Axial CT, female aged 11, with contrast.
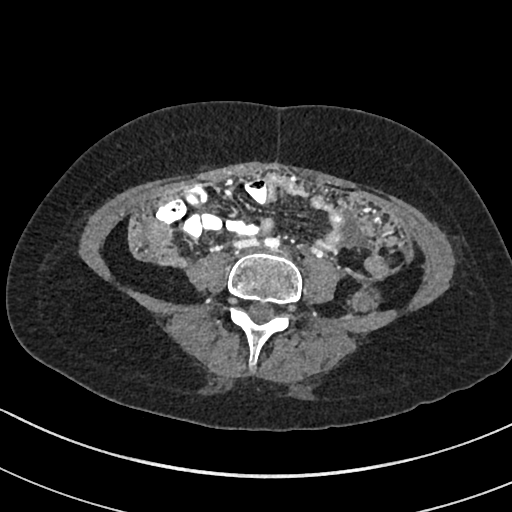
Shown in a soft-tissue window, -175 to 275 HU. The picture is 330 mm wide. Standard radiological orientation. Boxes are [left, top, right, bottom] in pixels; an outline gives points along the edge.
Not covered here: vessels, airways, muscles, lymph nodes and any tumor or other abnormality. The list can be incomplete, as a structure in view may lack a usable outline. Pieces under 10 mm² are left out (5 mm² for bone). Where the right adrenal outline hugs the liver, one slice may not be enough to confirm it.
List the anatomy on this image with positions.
- Small intestine: outline 198,185 206,190 208,194 207,199 199,207 188,205 184,220 197,212 211,213 224,221 226,219 243,220 246,224 253,223 259,226 263,219 271,218 274,222 272,231 265,236 250,237 233,233 224,228 220,230 203,228 199,240 195,241 180,229 177,221 168,225 156,218 156,211 161,205 175,198 184,190; outline 271,173 286,175 292,181 296,182 302,190 308,192 308,195 303,198 298,195 288,194 283,190 279,189 277,191 278,198 275,201 265,204 258,203 247,192 244,185 251,180 263,178; outline 317,194 320,195 327,202 334,204 335,208 341,213 343,217 342,233 344,238 344,244 339,249 332,251 324,251 316,247 314,244 316,239 324,238 330,232 332,227 328,214 321,209 313,208 310,204 310,198
- Large intestine: outline 149,219 163,223 169,231 167,239 159,247 150,247 144,240 142,228 146,221; outline 371,256 380,256 386,261 387,270 384,273 380,275 374,275 364,267 364,261
- Skeleton: outline 253,254 267,254 283,258 299,270 301,279 299,298 295,301 278,303 246,299 233,294 228,288 230,272 241,258; outline 232,309 244,312 255,324 258,325 265,324 274,318 286,318 287,326 280,331 272,333 267,338 261,346 255,361 252,362 250,360 250,346 246,333 239,325 233,321 230,312
- Outer skin contour: outline 215,100 273,106 319,104 361,110 393,120 443,151 469,180 510,250 510,363 467,389 398,417 357,427 274,433 218,431 131,409 95,395 32,357 10,326 6,283 16,245 40,203 77,159 120,126 162,108